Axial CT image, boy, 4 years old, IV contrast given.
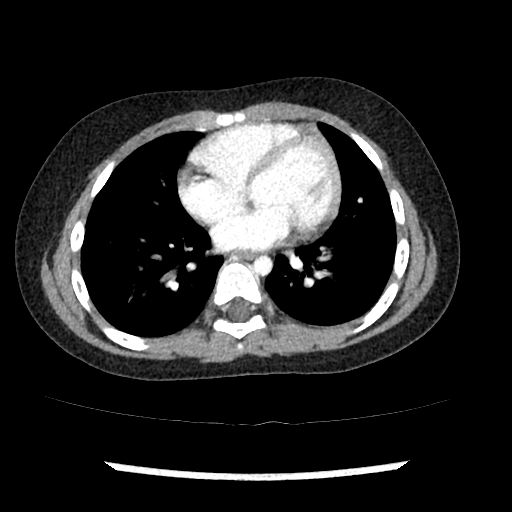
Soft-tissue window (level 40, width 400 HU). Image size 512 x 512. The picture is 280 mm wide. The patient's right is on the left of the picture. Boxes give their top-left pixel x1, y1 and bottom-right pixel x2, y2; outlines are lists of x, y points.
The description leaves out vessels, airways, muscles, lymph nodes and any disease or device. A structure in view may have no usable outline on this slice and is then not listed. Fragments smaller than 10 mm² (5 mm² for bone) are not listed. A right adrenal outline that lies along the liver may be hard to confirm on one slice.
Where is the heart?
Outline [272, 121, 315, 124, 328, 142, 337, 164, 341, 184, 339, 210, 325, 231, 308, 244, 239, 249, 219, 245, 184, 207, 178, 193, 178, 169, 189, 151, 207, 134, 229, 126]; area 51.8 cm².
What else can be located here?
Vertebral canal: x1=227 y1=298 x2=248 y2=321
Right lung: outline [177, 132, 197, 132, 200, 135, 177, 167, 175, 186, 179, 203, 209, 237, 203, 257, 220, 257, 222, 261, 211, 291, 190, 322, 164, 335, 136, 335, 113, 325, 90, 296, 82, 273, 86, 222, 95, 198, 121, 162, 141, 146] with a hole [151, 251, 160, 253, 164, 259, 161, 262, 151, 260, 148, 257] with a hole [194, 258, 198, 259, 200, 266, 189, 274, 183, 266] with a hole [134, 263, 149, 265, 139, 272, 132, 265] with a hole [177, 263, 182, 264, 177, 278, 180, 287, 177, 292, 172, 292, 160, 286, 157, 280]; area 54.0 cm²
Left lung: outline [324, 124, 352, 140, 375, 167, 385, 187, 395, 227, 393, 262, 379, 296, 360, 315, 329, 325, 308, 323, 287, 313, 266, 288, 266, 279, 278, 257, 287, 261, 306, 290, 325, 278, 337, 281, 331, 269, 318, 267, 338, 253, 337, 244, 318, 241, 334, 223, 342, 201, 342, 174, 334, 148, 320, 128]; x1=297 y1=246 x2=317 y2=262; area 35.6 cm²
Esophagus: x1=240 y1=250 x2=255 y2=260
Bone: x1=70 y1=222 x2=83 y2=251; outline [74, 270, 79, 273, 85, 285, 88, 295, 87, 302, 89, 309, 85, 308, 80, 303, 73, 290, 71, 276]; x1=91 y1=162 x2=113 y2=196; outline [105, 328, 112, 328, 126, 334, 135, 336, 141, 339, 147, 347, 140, 350, 125, 347, 112, 340, 104, 331]; x1=214 y1=263 x2=261 y2=305; outline [257, 315, 261, 317, 264, 326, 252, 330, 240, 338, 237, 338, 227, 332, 218, 331, 214, 327, 214, 323, 218, 320, 224, 320, 228, 323, 245, 323]; x1=216 y1=113 x2=244 y2=125; x1=237 y1=344 x2=243 y2=350; outline [352, 134, 359, 136, 374, 150, 380, 159, 382, 165, 381, 168, 379, 168, 368, 157, 353, 138]; outline [393, 283, 397, 285, 397, 291, 391, 303, 384, 312, 377, 319, 363, 329, 354, 331, 364, 322, 365, 317, 379, 301, 389, 286]; x1=390 y1=190 x2=404 y2=223; x1=394 y1=239 x2=409 y2=277
Body surface (skin): outline [300, 76, 343, 80, 379, 95, 408, 120, 430, 153, 449, 194, 459, 237, 455, 288, 436, 323, 416, 341, 388, 357, 335, 373, 145, 380, 102, 371, 58, 346, 37, 324, 23, 299, 16, 272, 15, 238, 28, 190, 46, 158, 67, 131, 94, 110, 139, 94, 221, 89]